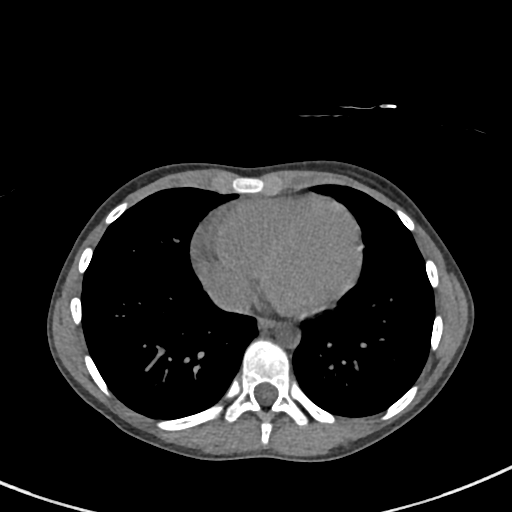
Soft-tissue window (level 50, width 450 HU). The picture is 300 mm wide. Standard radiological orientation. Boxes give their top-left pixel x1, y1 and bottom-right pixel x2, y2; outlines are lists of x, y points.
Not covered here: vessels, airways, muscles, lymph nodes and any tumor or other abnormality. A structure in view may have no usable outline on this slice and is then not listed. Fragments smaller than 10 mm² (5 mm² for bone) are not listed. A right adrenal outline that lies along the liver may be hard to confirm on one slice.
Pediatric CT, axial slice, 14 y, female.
Structures:
[{"structure": "spinal canal", "location": ["x1=255 y1=383 x2=277 y2=405"]},
{"structure": "right lung", "location": ["outline [173, 188, 197, 188, 231, 196, 212, 207, 197, 222, 187, 253, 193, 275, 208, 300, 224, 312, 253, 318, 257, 334, 245, 346, 233, 378, 212, 405, 182, 417, 163, 419, 139, 413, 121, 401, 98, 370, 82, 326, 82, 283, 94, 251, 108, 227, 145, 198] with a hole [156, 344, 162, 345, 166, 353, 145, 372, 143, 369, 155, 355] with a hole [201, 349, 206, 354, 198, 361, 195, 354] with a hole [198, 362, 202, 368, 194, 380, 191, 368] with a hole [167, 367, 170, 370, 166, 382, 159, 384]"]},
{"structure": "left lung", "location": ["outline [319, 186, 346, 186, 388, 208, 413, 237, 433, 293, 429, 350, 417, 378, 390, 405, 368, 415, 340, 415, 317, 405, 304, 392, 294, 372, 292, 358, 302, 341, 303, 323, 338, 312, 344, 306, 340, 301, 358, 283, 364, 264, 366, 244, 360, 224, 341, 201, 317, 191, 315, 188] with a hole [353, 359, 360, 366, 358, 372, 351, 363]"]},
{"structure": "heart", "location": ["outline [292, 193, 327, 196, 354, 219, 362, 243, 355, 282, 329, 307, 305, 319, 291, 320, 222, 309, 208, 294, 192, 264, 190, 244, 197, 227, 214, 209, 233, 200]"]},
{"structure": "esophagus", "location": ["x1=257 y1=317 x2=277 y2=331"]},
{"structure": "bones", "location": ["x1=70 y1=298 x2=81 y2=323", "x1=78 y1=248 x2=91 y2=272", "outline [86, 356, 88, 356, 93, 362, 105, 384, 107, 393, 105, 393, 99, 387, 88, 371, 85, 363]", "x1=106 y1=204 x2=126 y2=223", "outline [214, 407, 221, 408, 214, 417, 190, 427, 178, 430, 167, 430, 159, 426, 159, 424, 162, 422, 185, 418]", "outline [259, 341, 269, 342, 284, 353, 287, 359, 287, 394, 304, 416, 306, 420, 304, 424, 300, 425, 283, 410, 274, 411, 272, 409, 278, 397, 278, 389, 269, 381, 261, 381, 254, 386, 253, 396, 259, 406, 258, 410, 248, 409, 232, 421, 226, 418, 228, 407, 237, 400, 243, 391, 242, 382, 246, 352, 254, 343]", "x1=228 y1=381 x2=239 y2=396", "x1=233 y1=179 x2=262 y2=192", "x1=261 y1=423 x2=271 y2=443", "outline [294, 384, 312, 403, 330, 414, 333, 417, 333, 421, 321, 422, 316, 419, 297, 399, 292, 396, 291, 390]", "outline [414, 387, 416, 390, 411, 401, 403, 409, 394, 415, 384, 419, 383, 418, 388, 412, 388, 409]", "x1=398 y1=211 x2=413 y2=229", "x1=426 y1=261 x2=438 y2=286", "x1=431 y1=316 x2=442 y2=349"]},
{"structure": "skin surface", "location": ["outline [311, 160, 352, 164, 391, 182, 422, 213, 459, 268, 471, 294, 473, 325, 457, 365, 438, 393, 416, 415, 388, 435, 349, 455, 325, 461, 188, 457, 130, 435, 86, 402, 63, 376, 52, 356, 47, 318, 62, 267, 81, 231, 102, 203, 130, 180, 161, 166, 200, 162, 251, 168]"]}]